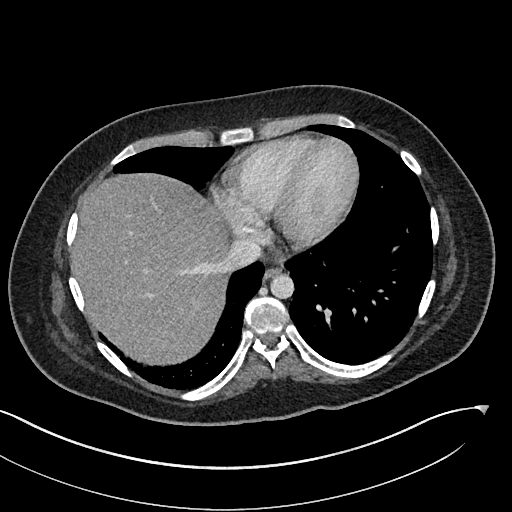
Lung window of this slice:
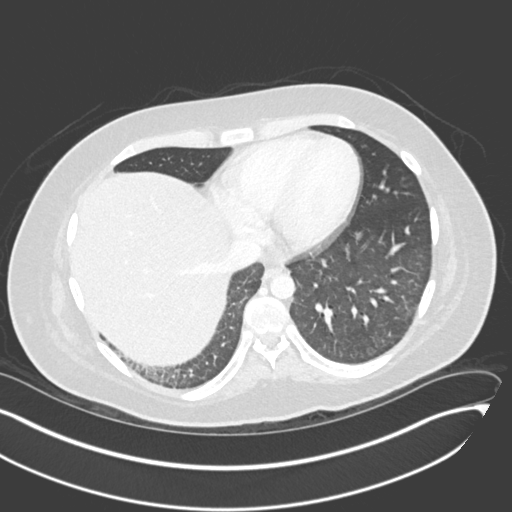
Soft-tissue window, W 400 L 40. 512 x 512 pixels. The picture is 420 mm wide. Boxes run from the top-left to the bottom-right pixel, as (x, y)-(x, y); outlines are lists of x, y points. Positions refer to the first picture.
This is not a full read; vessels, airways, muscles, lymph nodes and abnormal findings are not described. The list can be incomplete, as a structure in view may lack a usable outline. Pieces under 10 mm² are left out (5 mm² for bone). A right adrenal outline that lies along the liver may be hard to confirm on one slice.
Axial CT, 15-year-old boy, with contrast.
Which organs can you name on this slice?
Vertebral canal, right lung, left lung, heart, esophagus and liver.
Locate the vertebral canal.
Outline (267, 332) (274, 332) (277, 334) (278, 340) (275, 344) (267, 345) (262, 342) (261, 336).
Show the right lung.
Outline (166, 145) (230, 146) (233, 152) (207, 185) (200, 190) (160, 173) (115, 173) (113, 170) (119, 162) (130, 156) (150, 148); outline (255, 262) (259, 264) (259, 288) (245, 306) (237, 348) (227, 364) (213, 378) (192, 389) (171, 389) (149, 382) (126, 364) (123, 357) (150, 366) (178, 364) (193, 357) (208, 342) (215, 330) (226, 302) (230, 276); area 54.0 cm².
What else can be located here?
- Left lung: outline (319, 124) (359, 130) (392, 150) (417, 177) (429, 207) (431, 270) (413, 320) (390, 349) (362, 363) (341, 363) (323, 356) (306, 342) (290, 316) (296, 286) (286, 264) (299, 254) (306, 252) (311, 255) (312, 249) (317, 249) (346, 221) (360, 185) (360, 164) (352, 146) (335, 135) (312, 128) with a hole (398, 244) (400, 246) (391, 254) (391, 248) with a hole (317, 303) (332, 311) (331, 330) (323, 314) (315, 308) with a hole (352, 307) (358, 311) (355, 317) (351, 312); area 139.9 cm²
- Heart: outline (305, 131) (337, 138) (353, 151) (359, 179) (355, 198) (346, 216) (323, 238) (297, 252) (283, 243) (262, 246) (249, 239) (232, 236) (224, 217) (210, 198) (210, 188) (216, 176) (244, 146); area 89.9 cm²
- Esophagus: (264, 267)-(279, 278)
- Liver: outline (121, 173) (159, 174) (189, 185) (219, 212) (227, 227) (229, 248) (226, 255) (218, 261) (201, 261) (190, 271) (194, 275) (231, 274) (226, 281) (223, 308) (209, 338) (184, 361) (146, 364) (123, 352) (91, 321) (74, 276) (72, 249) (80, 204) (92, 188); area 160.0 cm²
- Bone: outline (73, 214) (77, 216) (77, 227) (75, 235) (69, 244) (67, 241) (67, 230) (69, 221); outline (70, 278) (73, 278) (77, 282) (82, 294) (84, 303) (81, 309) (78, 307) (70, 289); outline (98, 343) (103, 344) (115, 354) (126, 367) (129, 375) (119, 370) (100, 351); (112, 148)-(127, 163); outline (247, 331) (249, 331) (252, 334) (252, 336) (247, 337) (243, 343) (244, 347) (248, 344) (248, 346) (241, 364) (232, 377) (219, 389) (209, 395) (195, 400) (185, 399) (183, 397) (185, 394) (196, 390) (211, 381) (228, 365) (239, 348) (244, 333); outline (247, 128) (250, 129) (252, 132) (251, 139) (237, 141) (234, 143) (227, 143) (222, 140) (221, 137) (224, 133) (244, 130); outline (263, 297) (273, 298) (277, 300) (283, 306) (283, 311) (271, 304) (263, 303) (253, 310) (250, 317) (250, 323) (248, 323) (245, 317) (246, 308) (253, 300); outline (283, 335) (288, 342) (288, 345) (277, 355) (274, 360) (274, 366) (272, 367) (268, 359) (253, 347) (254, 343) (258, 339) (265, 346) (265, 351) (277, 350) (279, 348) (277, 345) (281, 341) (281, 337); (257, 329)-(265, 333); (270, 326)-(281, 331); outline (288, 326) (293, 326) (297, 333) (311, 349) (331, 362) (348, 366) (359, 366) (387, 355) (390, 357) (383, 365) (365, 375) (359, 377) (337, 376) (312, 365) (302, 357) (297, 346) (286, 331) (286, 328); outline (403, 151) (408, 153) (417, 162) (420, 168) (419, 173) (411, 169) (403, 160) (401, 156) (401, 153); outline (430, 281) (433, 281) (434, 289) (427, 308) (421, 316) (419, 313) (420, 303) (426, 287); outline (432, 208) (435, 211) (438, 224) (438, 235) (435, 243) (432, 236)
- Body surface (skin): outline (307, 84) (355, 88) (403, 108) (435, 135) (473, 186) (491, 227) (495, 270) (485, 315) (466, 349) (445, 365) (366, 401) (338, 409) (316, 409) (285, 419) (214, 427) (146, 419) (68, 391) (49, 379) (32, 361) (16, 332) (8, 298) (8, 274) (22, 223) (54, 167) (95, 131) (141, 110)